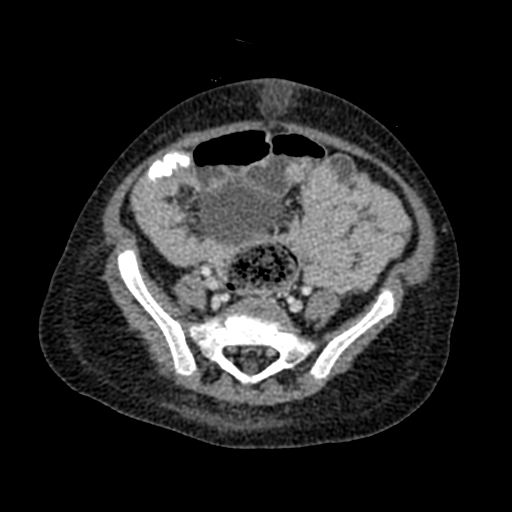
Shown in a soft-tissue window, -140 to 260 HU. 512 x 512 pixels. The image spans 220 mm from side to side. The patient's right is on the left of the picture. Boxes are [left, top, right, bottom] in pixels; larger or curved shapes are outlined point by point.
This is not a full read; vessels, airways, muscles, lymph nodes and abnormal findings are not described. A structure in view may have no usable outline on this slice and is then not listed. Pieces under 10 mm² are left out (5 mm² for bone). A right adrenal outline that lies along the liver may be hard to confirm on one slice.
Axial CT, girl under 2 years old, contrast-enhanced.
Anatomy:
The small intestine is at outline 250,126 305,134 319,142 327,150 328,157 337,153 349,156 359,173 366,173 376,185 389,190 402,202 411,222 409,240 397,258 387,261 366,291 351,288 338,293 302,280 300,255 290,243 277,236 296,230 304,218 301,180 282,196 242,179 227,181 207,191 180,182 171,195 162,196 162,200 172,200 179,205 199,243 209,239 232,246 225,249 216,261 202,259 177,265 161,253 142,231 132,213 129,196 139,177 158,158 188,138. The large intestine is at outline 263,238 274,238 289,246 296,253 299,259 299,271 293,282 286,289 274,293 235,294 227,291 220,283 219,274 220,262 225,253 245,242. Urinary bladder: outline 236,182 253,186 274,198 281,205 281,213 272,228 263,235 231,243 217,241 211,238 204,229 201,207 212,193. The skeleton is at outline 126,250 133,252 137,268 147,291 155,302 179,324 183,332 185,343 195,365 195,368 187,375 177,371 163,331 131,292 121,275 118,256; outline 234,315 244,315 261,322 276,323 279,332 292,334 299,342 309,343 313,347 305,354 295,349 289,351 285,361 292,364 290,367 284,367 254,382 243,382 208,355 210,350 199,343 205,339 205,334 202,331 198,331 195,337 190,331 193,326 199,327 215,320 221,327 225,327 225,321 with a hole 239,343 270,345 280,352 280,358 259,374 249,377 241,373 221,354 221,348 224,345; outline 386,290 392,295 392,311 373,323 350,342 335,359 325,376 318,378 311,373 316,361 328,344 334,338 357,324 372,309 380,295. Outer skin contour at outline 261,77 284,78 325,90 355,104 382,123 405,146 428,177 455,237 459,258 459,296 449,352 441,376 429,396 411,414 383,431 360,439 283,449 213,445 134,419 79,393 54,372 41,348 39,317 50,279 84,204 111,164 147,126 179,102 215,86.